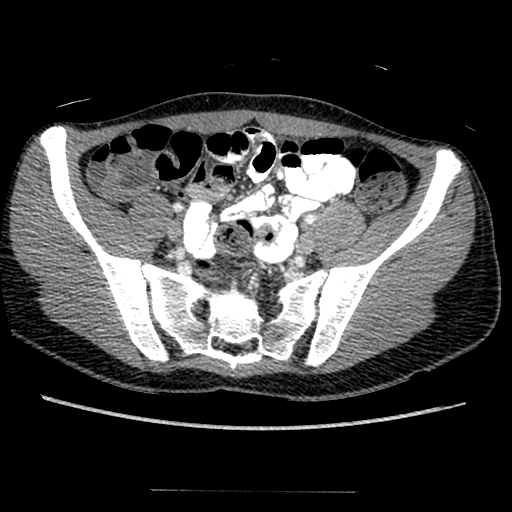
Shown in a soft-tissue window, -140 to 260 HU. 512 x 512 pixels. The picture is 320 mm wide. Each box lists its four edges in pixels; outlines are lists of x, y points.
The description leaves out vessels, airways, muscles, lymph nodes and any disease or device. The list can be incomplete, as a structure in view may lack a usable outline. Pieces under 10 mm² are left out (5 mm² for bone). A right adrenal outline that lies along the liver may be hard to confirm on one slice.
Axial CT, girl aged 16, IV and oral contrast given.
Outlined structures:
[{"structure": "large bowel", "location": ["outline (145, 123) (161, 123) (173, 129) (169, 143) (152, 159) (157, 184) (125, 200) (110, 200) (97, 195) (85, 181) (85, 169) (90, 155) (103, 142)", "left=192, top=258, right=222, bottom=282", "left=214, top=219, right=274, bottom=258", "outline (357, 143) (371, 143) (388, 150) (403, 170) (406, 179) (405, 196) (397, 206) (385, 213) (366, 214) (354, 201) (358, 172) (346, 159) (344, 153) (348, 147)"]},
{"structure": "small bowel", "location": ["outline (244, 126) (298, 138) (341, 138) (344, 141) (343, 157) (354, 170) (350, 191) (299, 217) (293, 250) (280, 262) (261, 259) (253, 254) (255, 244) (271, 243) (276, 232) (270, 223) (266, 221) (255, 227) (246, 217) (219, 223) (213, 233) (215, 252) (207, 257) (195, 256) (185, 247) (183, 240) (186, 208) (157, 176) (155, 159) (170, 144) (176, 131) (207, 135)"]},
{"structure": "bone", "location": ["outline (52, 127) (61, 127) (65, 131) (65, 157) (71, 192) (77, 210) (96, 242) (110, 255) (153, 265) (203, 287) (207, 292) (190, 308) (191, 314) (199, 321) (206, 321) (210, 316) (211, 295) (234, 290) (252, 300) (264, 324) (270, 326) (282, 312) (282, 307) (264, 297) (263, 292) (267, 288) (282, 290) (291, 281) (305, 279) (320, 270) (328, 272) (335, 267) (357, 266) (374, 260) (404, 232) (418, 212) (434, 173) (436, 154) (440, 150) (450, 151) (460, 167) (428, 226) (386, 258) (373, 273) (337, 347) (322, 362) (316, 365) (307, 362) (318, 321) (320, 288) (314, 300) (315, 317) (293, 342) (285, 359) (263, 354) (257, 361) (232, 367) (216, 357) (199, 352) (187, 353) (151, 313) (151, 323) (166, 354) (162, 361) (151, 359) (133, 342) (97, 256) (58, 207) (52, 189) (50, 162) (40, 141) (42, 134) with a hole (215, 335) (231, 342) (253, 337) (258, 350) (242, 356) (214, 350) (210, 341)"]},
{"structure": "body surface (skin)", "location": ["outline (201, 92) (289, 94) (314, 98) (340, 106) (400, 134) (436, 140) (457, 149) (475, 171) (493, 221) (501, 301) (495, 324) (486, 338) (473, 349) (395, 385) (324, 401) (288, 401) (231, 392) (163, 395) (135, 391) (96, 379) (22, 341) (12, 329) (1, 297) (1, 214) (16, 166) (30, 138) (44, 126) (55, 122) (107, 120) (171, 98)"]}]